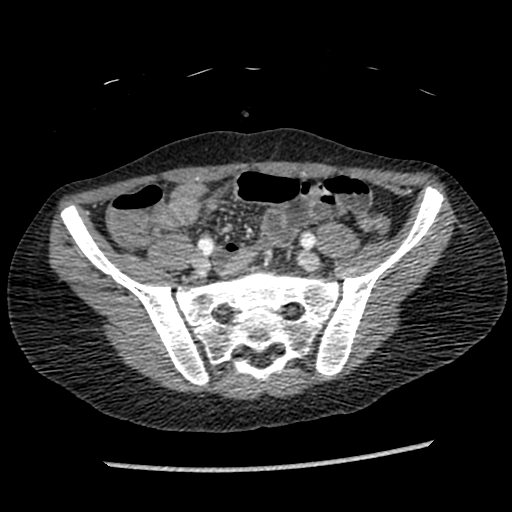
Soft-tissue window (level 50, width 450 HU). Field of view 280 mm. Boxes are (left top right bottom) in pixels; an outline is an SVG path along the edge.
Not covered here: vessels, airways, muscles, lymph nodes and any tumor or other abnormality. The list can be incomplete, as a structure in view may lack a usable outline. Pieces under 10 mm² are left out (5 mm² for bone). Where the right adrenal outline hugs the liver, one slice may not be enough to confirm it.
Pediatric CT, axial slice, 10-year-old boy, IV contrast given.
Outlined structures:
Large bowel: outline M148 182L158 183L165 192V198L152 214L149 242L143 250L130 252L118 245L110 235L106 225V208L115 194L129 191Z; outline M370 212H383L391 219L389 230L385 234L377 235L374 233H369L364 231L358 225L357 217Z
Small bowel: outline M242 170L300 179L354 176L370 186L371 205L362 213H349L308 225L288 246L268 248L238 274L222 277L212 265L214 248L223 242L253 243L268 209L266 205L240 201L228 191L208 215L184 229L156 233L152 230V219L177 185L217 182Z
Bone: outline M71 205L75 207L98 249L120 272L144 285L170 287L175 307L207 374L208 379L205 383H194L177 369L140 299L97 267L80 249L61 216L62 211Z; outline M260 273L316 279L338 285L334 306L315 335L313 349L288 359L280 371H273L264 378L239 372L235 363L242 360L263 370L286 353L282 342L273 341L262 349L239 343L231 350L228 359L212 363L206 345L194 331L197 326L189 323L176 298L179 287L186 292L191 288Z with a hole M225 301L241 310L234 320L238 324H221L208 315Z with a hole M289 301H298L306 310L293 322L273 312Z; outline M428 187L437 190L443 197L433 222L415 245L378 276L365 303L348 356L340 370L331 375L321 373L316 367L320 344L328 323L343 297L344 276L365 275L396 252L413 227Z
Body surface (skin): outline M277 128L303 130L383 156L428 162L449 173L488 220L509 272V297L490 331L458 358L354 413L227 433L162 431L116 419L81 401L30 364L10 324L6 302L8 272L24 232L56 190L112 170L189 136L222 130Z